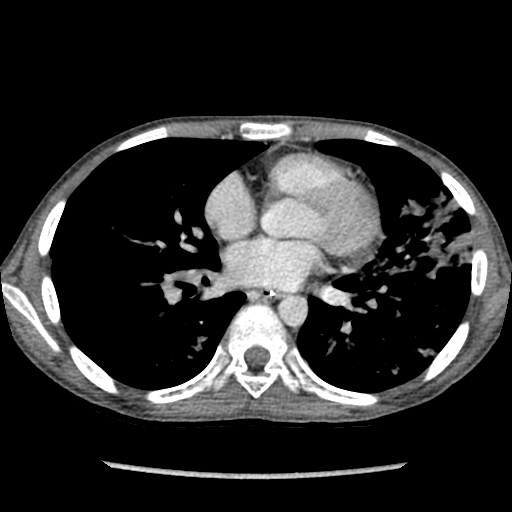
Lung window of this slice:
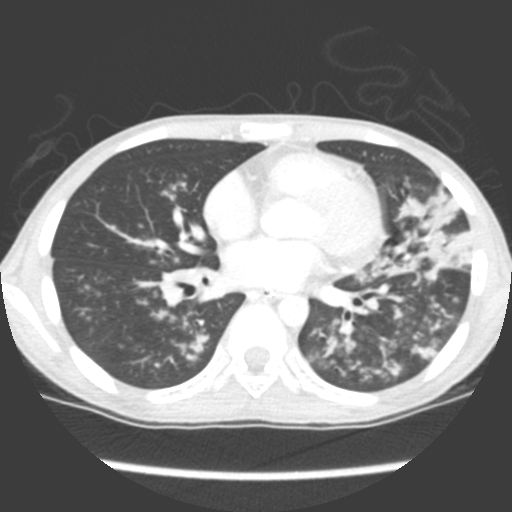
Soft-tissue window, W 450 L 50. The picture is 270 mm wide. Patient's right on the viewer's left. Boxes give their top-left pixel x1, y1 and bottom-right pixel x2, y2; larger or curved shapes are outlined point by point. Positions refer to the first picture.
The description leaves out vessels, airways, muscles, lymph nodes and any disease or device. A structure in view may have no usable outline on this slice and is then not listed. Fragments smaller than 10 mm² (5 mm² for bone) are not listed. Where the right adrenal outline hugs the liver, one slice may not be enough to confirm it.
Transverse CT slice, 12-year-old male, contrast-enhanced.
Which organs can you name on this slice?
Spinal canal, right lung, left lung, heart and esophagus.
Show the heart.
Outline [286, 146, 324, 152, 357, 166, 371, 182, 379, 210, 375, 247, 359, 266, 324, 283, 297, 288, 264, 283, 235, 268, 220, 250, 204, 214, 208, 196, 223, 179, 263, 152].
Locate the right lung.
Outline [164, 138, 259, 142, 264, 149, 223, 176, 205, 198, 203, 219, 217, 244, 219, 267, 216, 270, 190, 267, 165, 271, 160, 281, 137, 283, 142, 288, 158, 286, 169, 306, 175, 306, 184, 298, 183, 287, 187, 284, 195, 289, 188, 296, 190, 300, 196, 297, 200, 302, 206, 302, 231, 292, 240, 292, 245, 297, 231, 316, 211, 358, 198, 373, 176, 385, 143, 389, 113, 377, 88, 356, 66, 330, 52, 279, 54, 260, 50, 249, 68, 199, 105, 160, 123, 150] with a hole [177, 206, 183, 218, 181, 228, 173, 220] with a hole [190, 225, 198, 225, 204, 231, 203, 240, 197, 240, 191, 234] with a hole [182, 228, 189, 234, 187, 240, 200, 248, 198, 254, 186, 252, 177, 245] with a hole [121, 233, 142, 240, 161, 239, 168, 247, 159, 254, 156, 246, 150, 248, 129, 242] with a hole [199, 333, 208, 338, 204, 348, 195, 352, 189, 345].
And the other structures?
Spinal canal: x1=246 y1=347 x2=268 y2=366
Left lung: outline [426, 257, 433, 263, 423, 274, 429, 280, 434, 280, 441, 268, 470, 267, 469, 297, 455, 330, 438, 351, 432, 346, 418, 345, 411, 350, 423, 358, 430, 358, 427, 366, 410, 379, 379, 391, 354, 391, 325, 381, 298, 347, 298, 334, 310, 310, 308, 300, 316, 298, 329, 306, 366, 314, 367, 308, 378, 308, 377, 298, 370, 297, 362, 305, 355, 305, 353, 299, 360, 294, 334, 286, 336, 280, 354, 274, 362, 282, 366, 277, 364, 268, 369, 264, 374, 277, 413, 272, 420, 260] with a hole [383, 283, 388, 286, 383, 296, 365, 291, 376, 289] with a hole [342, 319, 351, 319, 354, 327, 350, 338, 356, 344, 349, 351, 343, 342, 345, 335, 339, 332] with a hole [330, 336, 333, 336, 338, 344, 330, 354, 325, 356, 327, 340] with a hole [394, 363, 400, 367, 396, 376, 388, 369]; outline [324, 140, 361, 140, 400, 148, 427, 165, 446, 188, 447, 192, 444, 192, 440, 187, 437, 195, 425, 204, 408, 197, 399, 208, 399, 218, 415, 217, 420, 227, 427, 232, 422, 237, 418, 237, 415, 232, 405, 234, 407, 238, 393, 249, 402, 256, 397, 263, 380, 256, 380, 249, 388, 236, 382, 225, 380, 201, 370, 176, 360, 164, 321, 151, 317, 144]; x1=407 y1=241 x2=421 y2=254; outline [460, 209, 465, 213, 467, 217, 469, 223, 468, 229, 459, 233, 447, 235, 441, 228, 445, 224, 447, 224]
Esophagus: x1=257 y1=287 x2=278 y2=301
Skeleton: outline [3, 284, 16, 287, 25, 296, 35, 311, 41, 325, 57, 345, 57, 350, 52, 348, 36, 327, 12, 304, 5, 295, 5, 291, 3, 290]; outline [59, 202, 63, 202, 63, 209, 55, 227, 49, 248, 44, 254, 42, 254, 38, 248, 39, 237, 46, 218]; x1=41 y1=277 x2=59 y2=322; outline [72, 348, 76, 348, 79, 350, 111, 379, 113, 386, 115, 388, 114, 392, 107, 391, 96, 385, 81, 372, 72, 358, 70, 351]; outline [162, 127, 166, 130, 165, 136, 150, 139, 130, 147, 118, 149, 127, 140]; outline [219, 346, 227, 354, 227, 363, 212, 378, 209, 385, 204, 386, 201, 390, 197, 391, 189, 397, 171, 402, 156, 403, 148, 398, 148, 395, 151, 392, 178, 386, 198, 375, 212, 360]; outline [256, 305, 266, 306, 281, 325, 281, 337, 287, 346, 281, 360, 293, 380, 298, 377, 286, 359, 294, 348, 309, 369, 324, 382, 342, 390, 370, 395, 376, 400, 367, 405, 336, 402, 304, 388, 299, 381, 292, 389, 279, 374, 254, 397, 234, 372, 226, 374, 225, 371, 233, 359, 228, 345, 234, 322, 242, 311] with a hole [253, 344, 259, 344, 270, 352, 270, 359, 264, 368, 270, 374, 268, 377, 242, 373, 247, 367, 243, 353]; x1=240 y1=123 x2=289 y2=139; x1=365 y1=131 x2=395 y2=144; outline [463, 324, 467, 324, 468, 330, 464, 342, 458, 352, 440, 372, 433, 377, 426, 379, 430, 366, 435, 358, 444, 348, 458, 328]; outline [443, 173, 450, 175, 467, 192, 474, 207, 473, 213, 468, 212, 457, 202, 452, 192, 442, 179]; x1=472 y1=250 x2=487 y2=294
Outer skin contour: outline [242, 115, 316, 116, 382, 126, 438, 152, 471, 181, 510, 247, 511, 272, 510, 301, 499, 332, 488, 352, 467, 374, 429, 401, 365, 421, 171, 423, 128, 417, 85, 401, 54, 382, 30, 361, 14, 337, 1, 301, 0, 263, 51, 187, 88, 152, 142, 124, 185, 116]